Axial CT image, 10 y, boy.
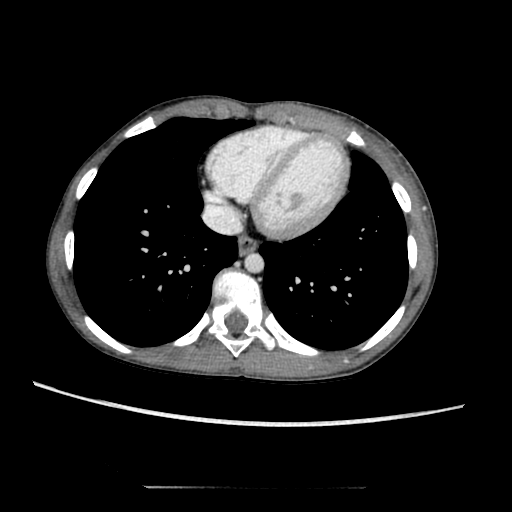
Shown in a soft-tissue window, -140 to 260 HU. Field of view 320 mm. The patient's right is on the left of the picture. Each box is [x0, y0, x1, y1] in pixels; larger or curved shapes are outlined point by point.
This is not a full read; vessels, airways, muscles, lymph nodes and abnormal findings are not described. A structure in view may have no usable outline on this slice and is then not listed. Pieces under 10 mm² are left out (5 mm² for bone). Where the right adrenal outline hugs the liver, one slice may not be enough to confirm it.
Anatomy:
| Organ or tissue | Where |
|---|---|
| Spinal canal | [225, 312, 247, 333] |
| Right lung | outline 173,118 250,122 246,127 216,139 201,152 195,164 195,181 203,203 199,217 212,232 235,239 237,256 213,276 207,306 188,331 157,345 132,345 105,331 82,304 74,280 74,223 80,201 116,148 125,140 153,130 with a hole 141,229 147,229 150,235 146,238 139,232 with a hole 185,263 192,268 180,275 177,271 |
| Left lung | outline 354,152 366,156 380,168 401,211 405,223 407,283 397,308 375,332 349,347 325,349 297,339 276,318 264,294 266,262 260,247 265,242 283,244 299,238 317,228 334,211 351,191 |
| Heart | outline 274,124 323,132 339,141 350,162 349,180 340,199 319,223 291,239 272,239 251,225 234,234 208,226 202,215 203,166 208,153 229,134 |
| Esophagus | [239, 235, 255, 256] |
| Bones | [64, 232, 73, 268]; outline 93,168 96,171 95,175 83,194 79,198 77,197 76,190 80,180 88,171; outline 86,317 89,318 111,338 127,348 129,352 122,352 101,340 86,325; outline 148,117 152,119 154,127 134,135 125,135 129,129 142,122; outline 205,314 208,315 209,321 200,331 196,339 185,345 176,345 175,342 192,330; outline 228,272 237,272 256,283 262,312 259,324 273,339 273,347 268,348 259,337 254,336 235,356 214,333 209,331 214,323 212,317 214,308 228,301 225,294 216,292 218,280 with a hole 235,309 242,312 248,319 248,324 244,331 250,337 246,340 228,340 224,337 227,329 223,319; outline 270,314 287,334 302,344 312,348 317,353 314,355 304,355 281,347 278,344 278,341 274,335 265,324 265,320; [347, 131, 363, 145]; outline 402,306 404,308 402,316 393,329 371,347 367,349 362,349 368,341; outline 396,182 406,191 409,196 411,205 409,211 404,211 394,194 392,187; [408, 235, 417, 267] |
| Skin surface | outline 196,95 224,96 244,102 293,100 339,110 380,133 414,170 429,201 435,223 435,280 412,326 370,366 343,379 293,384 161,373 105,355 79,334 61,309 48,281 46,246 54,216 72,178 91,156 140,113 167,100 |